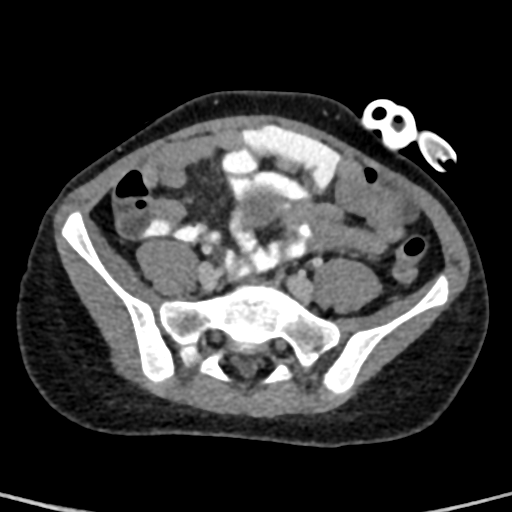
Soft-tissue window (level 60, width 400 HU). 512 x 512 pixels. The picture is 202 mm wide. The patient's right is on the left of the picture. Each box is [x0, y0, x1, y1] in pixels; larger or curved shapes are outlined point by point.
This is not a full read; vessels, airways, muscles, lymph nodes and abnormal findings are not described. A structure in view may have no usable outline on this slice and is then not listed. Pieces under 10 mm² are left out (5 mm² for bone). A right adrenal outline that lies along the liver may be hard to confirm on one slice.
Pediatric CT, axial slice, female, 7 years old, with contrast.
Structures:
Small intestine: outline 267,124 276,124 313,138 360,164 357,170 338,168 324,193 312,196 314,202 327,202 338,207 348,227 371,231 384,226 400,226 404,230 403,237 390,243 379,254 344,248 312,251 230,283 216,248 209,243 171,236 129,239 118,233 112,191 128,169 139,165 155,150 175,142 224,129 241,130 with a hole 255,187 273,191 283,204 280,216 284,225 283,236 264,246 259,244 253,229 241,220 238,211 242,196
Urinary bladder: [241, 189, 280, 226]
Large intestine: outline 366,166 383,171 412,198 417,206 417,214 412,221 404,225 376,226 336,203 334,191 338,172 340,170 359,172; [391, 234, 425, 282]
Skeleton: outline 74,213 81,217 91,245 110,277 125,292 144,302 150,308 161,338 171,356 173,370 168,377 154,381 146,375 142,367 134,325 126,304 63,235 64,225; outline 245,286 272,288 294,300 314,316 333,324 339,333 337,342 305,365 294,345 284,337 272,337 246,346 222,329 208,327 193,343 193,356 185,359 182,355 184,346 161,321 162,306 168,302 220,298; [202, 356, 224, 379]; [269, 366, 288, 381]; outline 440,278 444,278 447,283 447,297 441,304 427,308 407,318 385,334 366,356 352,384 346,390 335,392 326,385 324,380 326,374 341,355 348,341 355,334 383,326 404,315 428,293
Outer skin contour: outline 222,90 293,90 341,103 389,147 427,173 461,211 485,269 489,286 489,323 477,360 461,390 445,412 422,431 387,443 335,449 312,449 228,437 122,437 92,431 69,421 48,405 32,384 18,349 16,296 30,247 52,201 83,168 149,120 197,96